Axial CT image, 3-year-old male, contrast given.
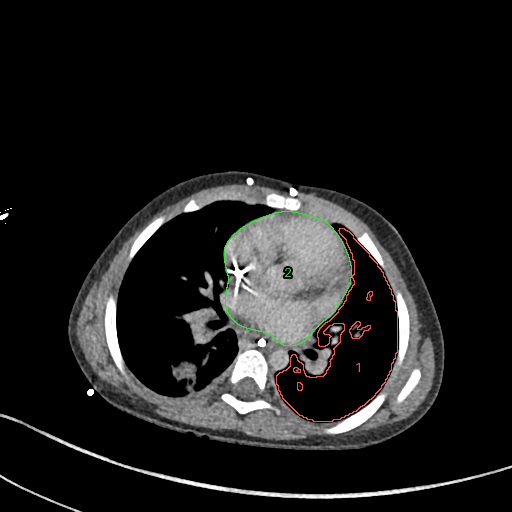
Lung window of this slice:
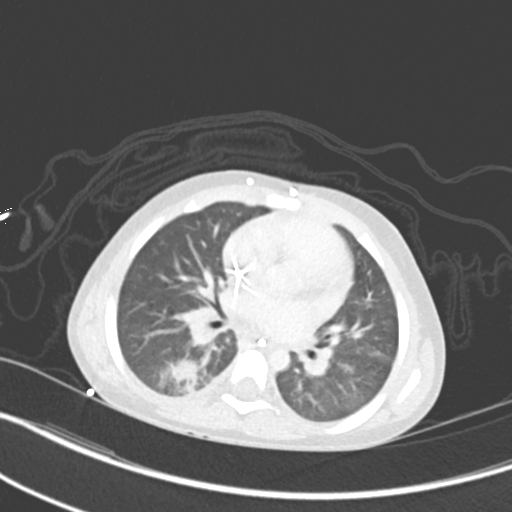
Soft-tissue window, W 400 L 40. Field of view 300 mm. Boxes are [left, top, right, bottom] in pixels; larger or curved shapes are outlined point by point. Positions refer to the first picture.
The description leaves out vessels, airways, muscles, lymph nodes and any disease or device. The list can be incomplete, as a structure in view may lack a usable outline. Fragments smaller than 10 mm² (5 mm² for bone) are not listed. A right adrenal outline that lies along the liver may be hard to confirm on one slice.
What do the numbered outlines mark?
1: left lung
2: heart
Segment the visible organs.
- Right lung: outline 215,202 242,202 247,206 265,206 269,211 240,225 223,244 221,259 226,278 217,279 218,288 210,271 203,271 205,284 198,285 196,291 214,305 208,303 174,316 189,328 191,344 206,346 206,349 198,364 191,359 180,359 175,364 170,363 160,374 162,379 168,376 180,394 159,393 136,376 122,354 116,324 120,287 138,251 165,224; outline 227,330 231,330 235,335 235,345 237,347 237,351 230,363 222,371 210,378 209,380 202,382 202,376 199,374 200,371 210,359 210,353 213,350 219,350 214,343 214,339 221,332 225,332
- Heart: outline 281,211 298,212 326,221 341,239 351,265 349,286 335,311 304,341 295,345 283,345 268,333 237,324 225,306 228,276 224,247 227,241 250,222
- Spinal canal: [234, 377, 259, 401]
- Esophagus: [245, 333, 273, 355]
- Left lung: outline 339,228 349,231 369,253 391,289 397,311 397,352 385,382 364,405 340,419 313,421 299,415 282,398 276,375 290,365 292,354 296,355 305,374 310,377 322,376 330,365 333,348 340,341 344,325 334,323 323,332 331,336 325,346 318,345 317,332 338,311 354,283 354,261 with a hole 357,321 360,323 358,329 370,327 358,338 353,338 349,330
- Bones: outline 110,301 113,302 115,307 115,332 121,359 121,364 119,366 115,362 110,352 106,339 106,308; outline 158,219 161,221 159,226 133,254 131,251 136,239 149,225; [186, 202, 196, 210]; outline 225,394 228,394 242,402 255,402 261,400 267,403 268,405 267,407 241,413 223,399 223,396; [232, 350, 267, 387]; [268, 194, 298, 209]; outline 379,396 383,398 380,405 366,420 346,431 338,433 333,433 330,431 332,428 366,407; [360, 235, 381, 263]; [398, 296, 409, 357]; [398, 370, 419, 400]
- Skin surface: outline 226,171 251,172 340,192 375,210 400,235 435,308 444,350 441,382 435,399 411,426 386,441 354,449 260,447 209,439 150,423 114,407 92,389 74,356 68,332 72,307 88,272 124,225 155,197 191,178